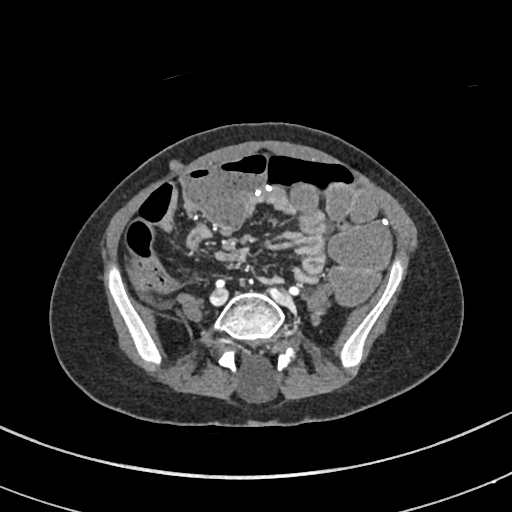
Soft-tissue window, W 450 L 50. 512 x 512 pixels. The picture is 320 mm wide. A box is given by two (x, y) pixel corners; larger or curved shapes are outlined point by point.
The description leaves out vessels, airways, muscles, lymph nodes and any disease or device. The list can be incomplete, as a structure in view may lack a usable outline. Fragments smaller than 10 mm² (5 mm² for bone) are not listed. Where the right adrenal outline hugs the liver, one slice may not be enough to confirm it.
Axial CT image, 9 y, girl, contrast given.
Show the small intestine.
At (184, 205)-(196, 217); outline (200, 223) (203, 223) (207, 226) (212, 234) (212, 237) (204, 238) (200, 242) (197, 250) (191, 250) (186, 245) (185, 238) (187, 234); outline (243, 248) (248, 249) (242, 264) (236, 269) (225, 266) (221, 261) (214, 257) (214, 254) (216, 252) (234, 252); outline (266, 186) (283, 189) (286, 193) (287, 201) (295, 213) (293, 215) (288, 215) (269, 203) (259, 202) (255, 207) (255, 212) (253, 216) (249, 218) (247, 216) (255, 190) (260, 187); (260, 276)-(283, 284); outline (317, 211) (320, 211) (331, 222) (335, 227) (335, 231) (327, 239) (325, 264) (319, 275) (318, 282) (315, 284) (303, 284) (294, 279) (294, 272) (302, 263) (302, 258) (291, 248) (269, 250) (263, 245) (263, 242) (283, 232) (296, 231) (299, 227) (299, 216).
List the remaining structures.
Large intestine: outline (168, 180) (173, 182) (177, 191) (173, 228) (168, 232) (153, 225) (151, 227) (153, 234) (151, 250) (166, 272) (178, 280) (181, 286) (168, 293) (151, 293) (139, 289) (132, 280) (130, 254) (124, 243) (124, 233) (147, 196); outline (256, 153) (334, 162) (348, 168) (357, 178) (383, 214) (392, 239) (392, 252) (381, 281) (369, 297) (352, 306) (335, 300) (335, 291) (328, 280) (333, 265) (326, 248) (338, 228) (328, 216) (324, 197) (319, 199) (313, 211) (301, 213) (291, 205) (283, 186) (258, 186) (251, 194) (242, 225) (230, 235) (221, 233) (220, 228) (202, 211) (187, 204) (179, 184) (183, 173)
Bones: outline (114, 268) (119, 273) (121, 283) (129, 302) (147, 330) (158, 351) (160, 356) (158, 363) (144, 359) (138, 352) (134, 339) (109, 288) (109, 274); (214, 293)-(284, 339); (219, 351)-(235, 371); (277, 348)-(293, 370); outline (396, 262) (399, 262) (402, 269) (401, 278) (395, 290) (369, 329) (363, 342) (362, 353) (359, 361) (355, 365) (347, 367) (342, 362) (341, 352) (343, 347) (382, 297) (388, 284) (392, 267)
Skin surface: outline (251, 122) (298, 124) (337, 136) (377, 161) (422, 202) (445, 239) (461, 283) (463, 319) (453, 351) (433, 374) (409, 391) (355, 415) (332, 421) (287, 427) (168, 425) (142, 421) (101, 406) (67, 375) (56, 356) (50, 335) (52, 291) (72, 243) (99, 205) (149, 158) (193, 134) (219, 126)